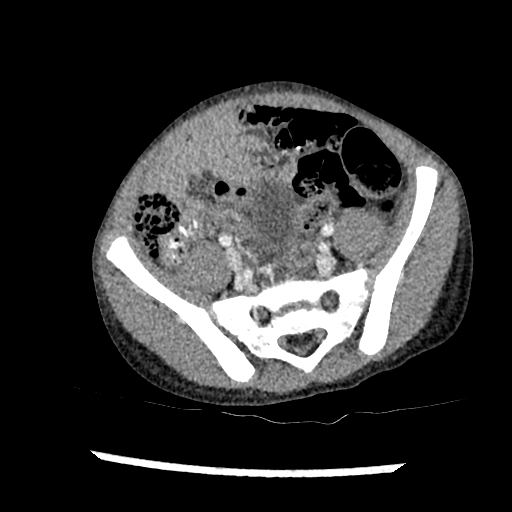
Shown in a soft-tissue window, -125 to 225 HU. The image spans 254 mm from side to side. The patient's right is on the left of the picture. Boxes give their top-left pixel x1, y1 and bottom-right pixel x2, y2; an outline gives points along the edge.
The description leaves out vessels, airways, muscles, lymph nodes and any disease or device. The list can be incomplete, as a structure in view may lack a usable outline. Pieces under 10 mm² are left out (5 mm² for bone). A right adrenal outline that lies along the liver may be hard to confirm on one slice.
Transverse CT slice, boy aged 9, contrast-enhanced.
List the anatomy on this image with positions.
[{"structure": "large intestine", "location": ["outline [148, 191, 158, 191, 169, 195, 176, 202, 182, 214, 178, 227, 163, 238, 162, 252, 156, 259, 149, 259, 140, 251, 130, 228, 132, 204, 138, 195]", "outline [326, 191, 334, 196, 337, 210, 331, 219, 316, 232, 317, 242, 313, 262, 309, 268, 301, 273, 291, 276, 284, 275, 276, 268, 276, 264, 290, 239, 296, 211, 302, 203]", "outline [360, 125, 374, 130, 399, 160, 403, 170, 404, 181, 399, 201, 395, 210, 386, 216, 374, 210, 370, 199, 349, 176, 340, 156, 340, 142, 345, 133]"]},
{"structure": "small intestine", "location": ["outline [248, 103, 290, 104, 346, 112, 357, 117, 360, 122, 341, 135, 338, 154, 346, 175, 367, 198, 370, 208, 340, 209, 338, 199, 328, 189, 295, 207, 283, 181, 262, 177, 251, 191, 248, 221, 260, 239, 284, 244, 278, 257, 273, 262, 248, 266, 233, 236, 229, 232, 221, 232, 200, 239, 179, 268, 175, 272, 168, 271, 158, 260, 164, 252, 165, 238, 180, 228, 184, 213, 179, 202, 168, 192, 157, 188, 142, 190, 146, 171, 160, 151, 181, 134, 220, 112]"]},
{"structure": "urinary bladder", "location": ["x1=251 y1=179 x2=291 y2=241"]},
{"structure": "bones", "location": ["outline [122, 236, 140, 263, 158, 282, 183, 300, 202, 308, 212, 323, 243, 353, 254, 369, 247, 381, 238, 381, 229, 376, 207, 345, 175, 311, 144, 291, 106, 256, 112, 242]", "outline [360, 268, 367, 275, 364, 281, 367, 295, 358, 304, 361, 310, 352, 330, 307, 372, 283, 359, 262, 357, 252, 352, 236, 334, 220, 324, 212, 308, 215, 302, 237, 296, 255, 297, 287, 281, 328, 281] with a hole [331, 288, 340, 295, 340, 307, 328, 314, 317, 309, 317, 299] with a hole [258, 304, 276, 313, 276, 318, 266, 328, 259, 328, 249, 316, 251, 306] with a hole [313, 327, 322, 327, 328, 334, 310, 356, 301, 358, 278, 346, 277, 339, 281, 335]", "outline [420, 166, 430, 167, 437, 172, 432, 204, 424, 226, 402, 266, 392, 300, 385, 342, 375, 353, 367, 354, 360, 349, 359, 344, 369, 311, 375, 278, 397, 249, 409, 225, 416, 197, 416, 169]"]},
{"structure": "skin surface", "location": ["outline [266, 81, 299, 82, 329, 92, 408, 133, 449, 166, 463, 191, 470, 221, 473, 268, 469, 300, 459, 326, 444, 342, 352, 387, 259, 407, 199, 403, 156, 387, 138, 374, 118, 351, 106, 329, 96, 297, 92, 271, 94, 243, 106, 210, 124, 176, 169, 123, 210, 96]"]}]